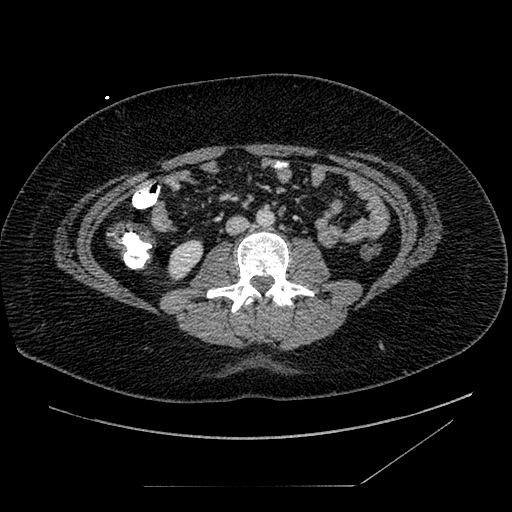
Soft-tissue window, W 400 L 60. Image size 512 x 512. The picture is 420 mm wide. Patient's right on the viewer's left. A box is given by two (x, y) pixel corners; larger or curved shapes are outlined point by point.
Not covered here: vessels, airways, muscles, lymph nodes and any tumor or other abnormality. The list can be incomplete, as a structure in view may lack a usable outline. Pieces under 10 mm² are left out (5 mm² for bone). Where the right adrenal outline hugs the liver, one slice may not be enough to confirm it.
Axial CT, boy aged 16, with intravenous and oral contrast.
On this slice:
The large intestine is at (104, 221)-(157, 270); (360, 242)-(383, 261). Small intestine: outline (182, 169) (188, 170) (192, 174) (195, 181) (183, 182) (176, 191) (165, 186) (162, 188) (161, 198) (165, 208) (173, 220) (173, 226) (167, 231) (161, 231) (151, 222) (152, 208) (149, 207) (144, 210) (138, 208) (132, 202) (131, 197) (150, 180); (201, 160)-(219, 173); outline (271, 157) (283, 160) (291, 166) (292, 174) (287, 182) (281, 182) (272, 170) (261, 166) (260, 164) (265, 158); outline (312, 164) (327, 164) (344, 168) (361, 175) (370, 182) (386, 205) (389, 215) (387, 230) (377, 239) (355, 245) (325, 246) (316, 233) (315, 220) (334, 199) (341, 200) (334, 218) (340, 228) (357, 220) (366, 219) (368, 211) (363, 201) (341, 174) (327, 171) (321, 185) (317, 185) (310, 172). Right kidney: (168, 239)-(202, 277). The bones are at outline (261, 232) (274, 234) (283, 240) (289, 258) (285, 271) (286, 279) (292, 284) (305, 287) (311, 294) (299, 293) (292, 297) (289, 304) (278, 304) (267, 293) (274, 284) (274, 278) (264, 270) (261, 274) (253, 275) (249, 280) (257, 293) (251, 297) (250, 301) (244, 302) (236, 310) (232, 309) (233, 301) (226, 296) (209, 297) (207, 294) (210, 290) (229, 287) (239, 281) (238, 247) (248, 236). The skin surface is at outline (278, 72) (332, 80) (387, 102) (436, 136) (470, 170) (495, 211) (510, 264) (509, 282) (501, 308) (487, 331) (456, 357) (406, 379) (361, 393) (290, 403) (261, 397) (213, 405) (141, 401) (93, 387) (25, 357) (14, 338) (1, 290) (1, 227) (18, 192) (44, 155) (71, 128) (112, 102) (174, 84).